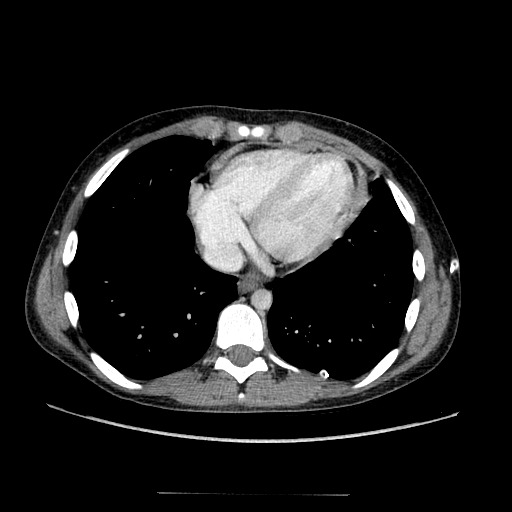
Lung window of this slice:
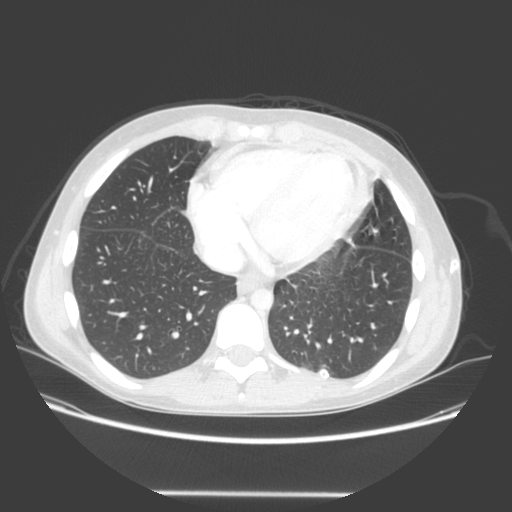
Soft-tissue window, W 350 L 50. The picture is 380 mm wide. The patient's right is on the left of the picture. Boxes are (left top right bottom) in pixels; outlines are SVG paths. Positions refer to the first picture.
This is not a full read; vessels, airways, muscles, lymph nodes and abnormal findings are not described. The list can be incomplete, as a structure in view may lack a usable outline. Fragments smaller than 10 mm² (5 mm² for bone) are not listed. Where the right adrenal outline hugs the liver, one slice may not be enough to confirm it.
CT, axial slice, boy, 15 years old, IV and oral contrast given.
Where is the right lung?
Outline M169 136L207 140L214 149L189 181L187 206L183 214L193 231V252L210 269L235 277L237 295L217 313L209 344L199 357L180 369L139 379L115 367L86 338L72 288V267L78 249L80 220L95 192L132 153Z.
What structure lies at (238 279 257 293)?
Esophagus.
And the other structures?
- Heart: outline M298 147L332 152L348 164L353 201L341 227L321 246L296 261L288 262L256 252L249 254L244 266L237 271L228 272L209 265L202 256L192 214V195L198 184L242 152Z
- Vertebral canal: (226 344 253 365)
- Left lung: outline M378 179L391 194L411 238V293L399 336L372 367L352 377H332L324 367L316 371L299 367L279 354L268 332L274 283L316 261L341 240L353 246L349 230L374 198L373 185Z
- Bone: (62 232 77 264); (64 292 77 325); outline M124 150H127L126 153L99 186L92 193L86 195L85 190L90 180L95 174L109 160Z; outline M92 354H95L101 358L127 380L137 384L139 387L130 388L120 385L111 380L94 363L91 355Z; outline M220 357H224L229 360L232 364L238 367H244L256 358H260L264 361L267 366V369L264 371H255L242 382H239L224 369L215 367V363L217 359Z; (217 304 263 350); (238 126 249 135); (252 127 263 135); outline M271 355L297 370L295 371L293 369L280 365L270 356Z; outline M393 350L398 351L397 355L391 364L379 376L364 385L358 387L355 386L365 379L372 370Z; outline M389 181L401 192L410 205L414 213V221L412 223L406 219L400 210L388 182Z; (405 299 419 330); (413 251 424 279)
- Body surface (skin): outline M187 106L299 110L330 116L374 134L409 163L427 189L447 229L459 264L461 298L457 328L446 354L431 371L394 393L354 407L299 413L207 415L166 411L113 397L74 373L38 344L26 320V288L50 217L72 174L96 146L123 126L156 112Z